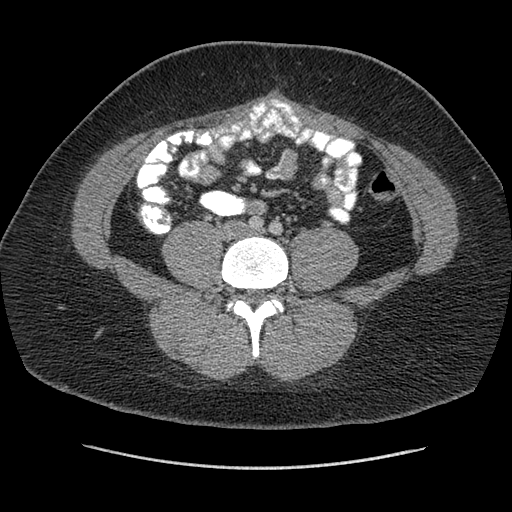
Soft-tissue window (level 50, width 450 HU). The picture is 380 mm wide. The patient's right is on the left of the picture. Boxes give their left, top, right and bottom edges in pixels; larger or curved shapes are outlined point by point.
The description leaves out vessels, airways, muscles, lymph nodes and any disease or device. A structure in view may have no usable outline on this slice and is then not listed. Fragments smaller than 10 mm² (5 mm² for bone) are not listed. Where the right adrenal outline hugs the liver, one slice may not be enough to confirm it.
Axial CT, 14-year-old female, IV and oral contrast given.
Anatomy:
The small intestine is at outline (264, 99) (287, 103) (311, 131) (357, 144) (361, 164) (348, 219) (340, 222) (330, 215) (322, 191) (311, 182) (319, 162) (304, 153) (298, 173) (288, 181) (248, 177) (236, 168) (208, 184) (170, 171) (163, 179) (171, 196) (171, 223) (158, 233) (143, 227) (138, 217) (142, 196) (137, 175) (149, 152) (177, 132) (230, 124); outline (215, 191) (227, 192) (240, 196) (247, 200) (260, 200) (266, 204) (266, 209) (262, 213) (247, 215) (221, 215) (214, 213) (210, 209) (202, 205) (200, 197) (203, 192). The large intestine is at outline (381, 169) (385, 170) (389, 174) (395, 181) (397, 186) (396, 193) (392, 197) (383, 200) (372, 197) (368, 190) (368, 186) (373, 175). Skeleton at outline (252, 237) (269, 239) (277, 244) (285, 254) (287, 274) (283, 280) (272, 287) (240, 288) (228, 283) (222, 277) (222, 264) (228, 250) (240, 240); outline (273, 299) (278, 301) (282, 305) (283, 309) (280, 311) (276, 308) (273, 314) (264, 318) (260, 326) (258, 336) (259, 353) (255, 357) (252, 354) (251, 333) (246, 319) (238, 315) (234, 311) (232, 305) (228, 307) (228, 304) (230, 303) (233, 305) (238, 300) (241, 300) (246, 303) (252, 312) (254, 312) (264, 302) (271, 301). Outer skin contour: outline (226, 40) (331, 46) (376, 58) (404, 73) (431, 94) (489, 164) (501, 186) (510, 219) (510, 292) (491, 354) (469, 393) (406, 417) (377, 423) (303, 429) (239, 429) (177, 423) (117, 411) (54, 389) (28, 370) (14, 338) (1, 293) (0, 240) (30, 184) (58, 145) (129, 76) (172, 52).